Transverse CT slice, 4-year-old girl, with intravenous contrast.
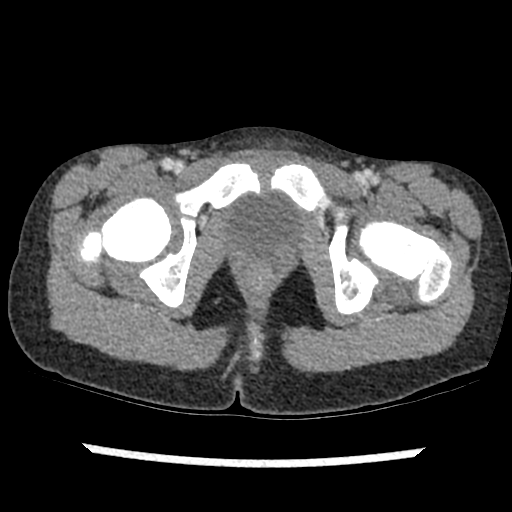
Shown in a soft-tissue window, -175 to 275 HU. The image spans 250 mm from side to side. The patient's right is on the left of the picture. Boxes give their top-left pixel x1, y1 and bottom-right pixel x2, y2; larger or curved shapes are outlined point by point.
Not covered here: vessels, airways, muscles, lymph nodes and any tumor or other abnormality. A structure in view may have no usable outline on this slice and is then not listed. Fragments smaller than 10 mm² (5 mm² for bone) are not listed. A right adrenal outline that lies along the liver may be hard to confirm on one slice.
Anatomy:
The upper right femur is at outline [139, 198, 151, 198, 165, 211, 170, 224, 170, 234, 163, 249, 152, 259, 127, 261, 112, 257, 102, 247, 96, 262, 85, 261, 80, 254, 84, 237, 92, 230, 99, 231, 116, 211]. Bladder at outline [264, 190, 280, 190, 292, 201, 299, 217, 299, 238, 294, 248, 285, 256, 272, 261, 255, 261, 241, 256, 232, 249, 227, 238, 227, 220, 233, 203, 240, 195, 249, 191]. The rectum is at x1=242 y1=267 x2=273 y2=309. Upper left femur at outline [370, 221, 399, 224, 432, 239, 441, 247, 451, 262, 451, 270, 447, 285, 439, 296, 428, 302, 422, 301, 417, 294, 419, 275, 407, 279, 371, 262, 365, 256, 359, 246, 359, 236, 362, 227]. Remaining bones at outline [183, 217, 193, 220, 195, 223, 196, 245, 186, 277, 183, 300, 176, 307, 171, 307, 160, 300, 144, 279, 140, 277, 140, 273, 147, 267, 164, 259, 168, 254, 176, 254, 181, 249, 184, 232, 180, 219]; outline [235, 163, 247, 164, 257, 174, 260, 185, 258, 193, 248, 190, 220, 208, 215, 208, 209, 201, 205, 201, 195, 216, 182, 213, 180, 204, 176, 201, 177, 194, 197, 187, 210, 178, 222, 166]; x1=271 y1=164 x2=328 y2=211; outline [340, 225, 344, 225, 347, 229, 344, 248, 347, 260, 350, 261, 353, 258, 358, 260, 370, 269, 378, 281, 372, 289, 369, 301, 364, 307, 358, 312, 349, 314, 340, 312, 335, 304, 335, 286, 328, 249, 336, 229]. The body surface (skin) is at outline [255, 126, 295, 130, 368, 156, 446, 164, 467, 174, 482, 187, 510, 241, 511, 272, 510, 300, 491, 353, 481, 367, 467, 375, 380, 405, 318, 415, 266, 415, 242, 408, 199, 411, 130, 399, 51, 373, 25, 354, 14, 335, 8, 314, 9, 279, 26, 212, 39, 187, 57, 167, 78, 154, 103, 146, 182, 142].